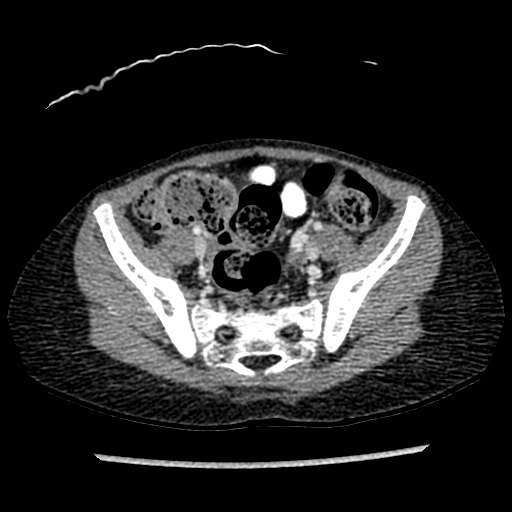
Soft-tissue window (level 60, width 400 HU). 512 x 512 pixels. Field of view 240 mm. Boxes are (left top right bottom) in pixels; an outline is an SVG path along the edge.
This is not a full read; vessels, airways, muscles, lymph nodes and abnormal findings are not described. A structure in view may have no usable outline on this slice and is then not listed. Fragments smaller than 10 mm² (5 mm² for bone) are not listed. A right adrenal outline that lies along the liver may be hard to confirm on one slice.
CT, axial slice, female, 5 years old, IV and oral contrast given.
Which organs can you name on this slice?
Large intestine and small intestine.
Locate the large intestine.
Outline M184 169L212 172L227 179L236 189L250 183L277 189L281 217L273 246L283 270L266 294L241 299L215 287L208 270L214 235L207 227L187 224L159 234L133 215L130 205L139 193L154 182Z; outline M317 163H331L350 168L377 192L378 210L370 228L354 230L348 227L335 217L324 199L307 191L304 184V173L310 166Z; 32.8 cm².
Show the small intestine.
Outline M265 169L272 170L293 182L301 191L304 201L299 213L296 216L288 215L283 210L281 189L278 186L264 185L259 181L258 174L260 171Z; 2.3 cm².
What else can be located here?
- Bones: outline M104 203L111 206L115 224L137 259L154 275L173 280L183 294L188 321L195 338V352L190 357L183 355L175 346L156 313L147 308L149 302L112 257L94 214V211Z; outline M315 299L322 306L321 327L314 341V351L310 350L303 360L278 372L266 373L282 359L280 355L251 353L239 357L237 360L252 370L253 375L240 374L223 366L212 369L205 361L203 343L198 340L192 325L191 314L195 306L220 314L223 310L238 316L252 312L271 316L279 310L291 306L301 307Z with a hole M228 322L241 332V336L232 345L219 342L213 337L214 330Z with a hole M292 322L304 330L297 342L276 334L277 329Z; outline M409 196L417 197L424 204L409 243L396 263L389 267L368 290L341 343L333 351H329L324 344V326L332 290L342 274L363 269L383 251L397 231Z
- Skin surface: outline M238 138L290 139L324 146L405 172L438 192L479 239L499 280L502 319L491 353L481 370L443 393L376 415L327 423L262 420L205 427L123 415L69 397L39 382L19 351L10 323L9 307L23 268L46 236L82 197L100 184L191 146Z